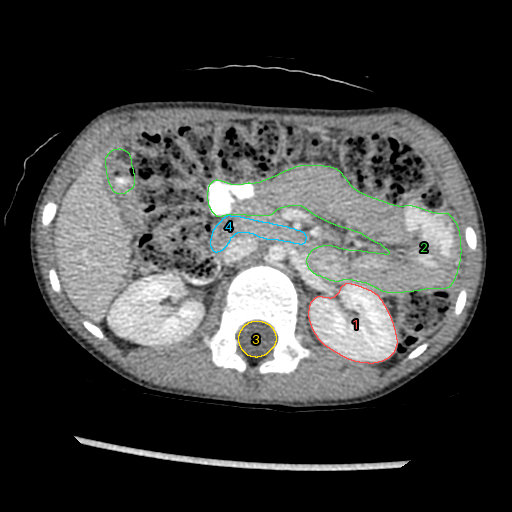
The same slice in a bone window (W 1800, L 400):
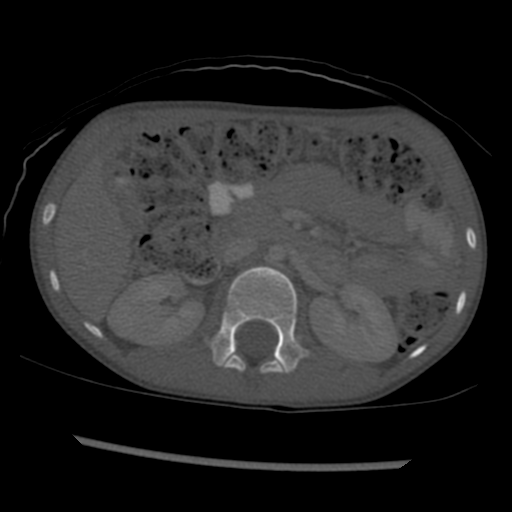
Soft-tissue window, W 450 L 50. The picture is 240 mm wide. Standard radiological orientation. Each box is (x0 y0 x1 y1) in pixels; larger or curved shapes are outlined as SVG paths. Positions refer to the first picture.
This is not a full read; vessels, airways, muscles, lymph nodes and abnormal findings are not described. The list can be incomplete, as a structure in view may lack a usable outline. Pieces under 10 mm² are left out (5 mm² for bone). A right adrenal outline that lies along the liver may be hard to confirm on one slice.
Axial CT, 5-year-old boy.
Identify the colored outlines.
1: left kidney
2: small intestine
3: spinal canal
4: duodenum
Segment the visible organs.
Liver: outline M93 155L102 163L107 185L132 239V256L125 281L97 321L83 314L68 296L60 277L55 249L56 224L62 202Z
Small intestine: (105 148 134 193); outline M299 165L336 168L355 189L390 204L448 213L457 224L461 248L459 266L451 285L386 292L351 279L329 280L313 273L306 263L310 251L318 246L389 252L361 233L330 223L300 205L281 207L270 215L222 216H216L208 205V186L213 180L231 184L254 183Z
Right kidney: outline M152 274H171L183 279L189 287L188 294L203 305V316L191 334L171 345L147 346L128 341L117 335L108 323V314L119 295L136 280Z
Large intestine: outline M242 118L353 126L398 134L427 155L441 179L449 202L442 210L414 203H396L358 189L337 166L317 162L297 163L256 181L234 182L214 177L206 186L205 204L215 218L208 245L213 253L220 255L216 277L206 284H193L176 273L151 271L132 279L135 235L117 199L132 192L136 186L134 161L130 150L122 144L124 140L144 130Z; outline M438 289L451 291L453 298L452 311L434 332L404 356L398 355L396 324L385 302L386 297Z
Duodenum: outline M227 215L240 216L294 228L304 232L306 239L304 243L299 244L277 239H266L248 232H238L230 238L229 242L222 250L215 252L210 246L212 231L222 218Z
Spinal canal: (238 321 276 357)
Left kidney: outline M345 283L371 290L385 305L397 339L395 350L388 358L373 363L348 359L324 345L314 333L308 317L310 302L317 296L333 297Z
Skeleton: (42 202 56 225); (49 270 59 291); (84 321 103 338); outline M259 266L272 268L286 276L296 293L293 334L299 345L309 353L288 373H262L259 369L274 358L273 352L278 342L273 326L262 319L244 322L234 335L235 353L245 364L242 371L217 365L207 342L220 328L230 285L241 272Z; (409 344 426 358); (455 290 466 314); (465 227 476 249)
Outer skin contour: outline M148 101H217L329 109L393 106L410 110L429 121L443 134L459 158L475 192L485 231L486 263L481 293L461 337L433 364L390 393L371 401L326 409L252 407L172 395L133 383L100 362L61 326L42 296L31 258L32 215L56 161L90 121L117 106Z